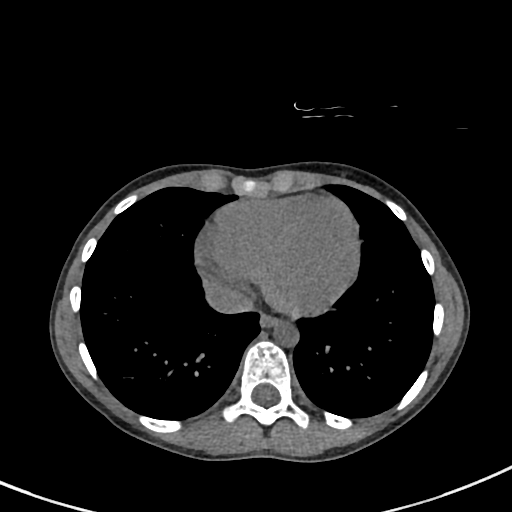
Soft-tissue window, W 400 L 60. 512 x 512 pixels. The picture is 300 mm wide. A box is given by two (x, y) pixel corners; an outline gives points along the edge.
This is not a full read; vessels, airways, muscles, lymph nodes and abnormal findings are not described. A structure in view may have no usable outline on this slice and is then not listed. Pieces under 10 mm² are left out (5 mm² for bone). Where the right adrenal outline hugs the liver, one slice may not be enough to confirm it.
Axial CT image, girl aged 14.
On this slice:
Right lung: outline (165, 188) (190, 188) (232, 198) (218, 205) (203, 219) (193, 238) (193, 267) (209, 308) (220, 314) (254, 312) (259, 318) (259, 332) (245, 346) (225, 390) (208, 407) (182, 419) (159, 419) (139, 413) (125, 405) (108, 388) (88, 350) (80, 316) (84, 271) (98, 241) (119, 214) with a hole (201, 351) (206, 356) (196, 364) (193, 361); area 91.2 cm²
Heart: outline (302, 188) (329, 192) (354, 216) (360, 232) (359, 264) (354, 280) (326, 310) (314, 316) (291, 317) (265, 307) (235, 313) (217, 311) (206, 298) (194, 260) (195, 241) (204, 224) (217, 209) (228, 203); area 59.9 cm²
Vertebral canal: (253, 383)-(279, 406)
Esophagus: (259, 314)-(279, 329)
Left lung: outline (330, 186) (348, 186) (358, 190) (386, 206) (401, 221) (419, 251) (433, 291) (431, 346) (423, 368) (398, 401) (378, 413) (362, 417) (339, 415) (315, 403) (302, 388) (294, 368) (294, 349) (301, 335) (300, 322) (336, 312) (336, 303) (355, 284) (362, 267) (362, 245) (366, 242) (362, 226) (349, 205) (332, 192) with a hole (327, 343) (332, 348) (326, 355) (323, 347); area 65.1 cm²
Bone: (69, 287)-(80, 311); (79, 343)-(95, 377); (81, 238)-(95, 261); (114, 196)-(135, 213); (140, 417)-(179, 432); outline (260, 342) (269, 342) (284, 354) (288, 366) (291, 401) (307, 416) (305, 427) (299, 425) (288, 415) (281, 415) (269, 424) (260, 422) (249, 413) (240, 413) (231, 421) (225, 418) (224, 411) (237, 404) (242, 397) (242, 376) (246, 356) (249, 350) with a hole (264, 381) (272, 383) (279, 390) (281, 396) (281, 401) (268, 409) (254, 404) (250, 399) (253, 387); (325, 412)-(350, 429); (387, 202)-(405, 219); outline (423, 372) (426, 372) (426, 378) (421, 389) (410, 402) (402, 408) (398, 409) (404, 396); (422, 250)-(434, 273); (433, 304)-(443, 334)
Body surface (skin): outline (307, 161) (345, 164) (383, 180) (416, 208) (446, 249) (465, 288) (469, 326) (459, 357) (443, 385) (413, 417) (388, 435) (351, 454) (326, 461) (299, 462) (265, 457) (225, 461) (195, 459) (142, 441) (114, 425) (73, 387) (58, 364) (50, 340) (49, 316) (56, 284) (84, 227) (118, 190) (158, 168) (177, 164) (260, 168)